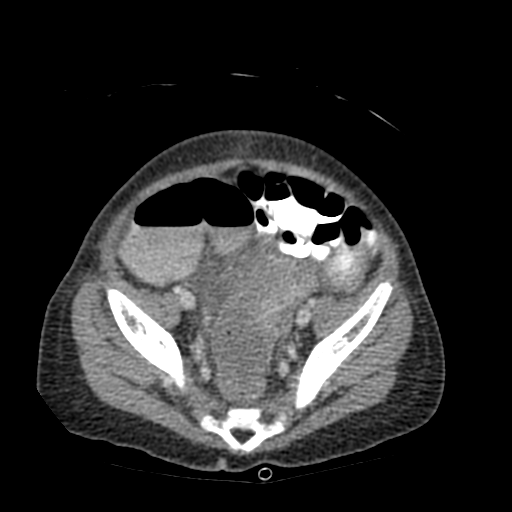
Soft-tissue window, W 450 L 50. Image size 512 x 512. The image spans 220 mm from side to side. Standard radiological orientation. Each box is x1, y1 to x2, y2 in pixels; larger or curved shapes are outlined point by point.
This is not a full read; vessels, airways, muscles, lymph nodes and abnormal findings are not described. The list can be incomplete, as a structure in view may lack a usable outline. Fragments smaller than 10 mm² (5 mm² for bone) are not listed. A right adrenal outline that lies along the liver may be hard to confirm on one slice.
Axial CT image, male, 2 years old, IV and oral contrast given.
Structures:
| Organ or tissue | Where |
|---|---|
| Small intestine | outline [241, 165, 301, 174, 334, 189, 369, 216, 379, 234, 380, 255, 357, 290, 332, 295, 307, 262, 271, 250, 263, 244, 256, 232, 254, 204, 234, 182, 234, 172]; 20.5 cm² |
| Large intestine | outline [198, 176, 226, 180, 246, 196, 254, 211, 249, 239, 233, 253, 219, 256, 207, 235, 191, 276, 162, 286, 140, 281, 127, 270, 117, 252, 130, 229, 135, 205, 167, 184]; outline [262, 252, 283, 254, 303, 263, 314, 273, 317, 279, 317, 287, 298, 303, 289, 305, 274, 293, 260, 287, 235, 284, 234, 280, 237, 272, 250, 259]; 24.3 cm² |
| Rectum | outline [241, 287, 273, 295, 285, 305, 285, 315, 273, 347, 265, 392, 258, 399, 236, 404, 226, 401, 220, 394, 210, 336, 222, 304, 234, 290]; 11.9 cm² |
| Bones | outline [110, 289, 122, 293, 172, 337, 182, 361, 184, 382, 181, 387, 174, 380, 170, 381, 172, 378, 167, 372, 149, 362, 125, 337, 110, 307, 108, 300, 108, 290]; outline [233, 409, 257, 409, 259, 410, 259, 416, 256, 420, 260, 424, 267, 428, 279, 421, 281, 422, 283, 429, 278, 433, 265, 438, 249, 451, 241, 448, 235, 449, 231, 447, 219, 434, 206, 429, 201, 424, 205, 416, 210, 416, 220, 428, 222, 423, 229, 417, 229, 411] with a hole [234, 426, 250, 427, 256, 433, 248, 441, 241, 445, 229, 432, 229, 429]; outline [385, 282, 391, 286, 391, 291, 370, 331, 325, 380, 326, 382, 322, 384, 310, 402, 302, 407, 297, 407, 296, 393, 299, 377, 312, 350, 350, 318, 376, 288] |
| Skin surface | outline [226, 129, 281, 133, 321, 148, 356, 174, 399, 225, 433, 310, 444, 354, 444, 383, 439, 403, 431, 416, 414, 430, 359, 453, 324, 463, 236, 473, 205, 472, 80, 435, 57, 416, 44, 398, 38, 384, 37, 360, 46, 309, 100, 210, 139, 168, 161, 151, 192, 136] |